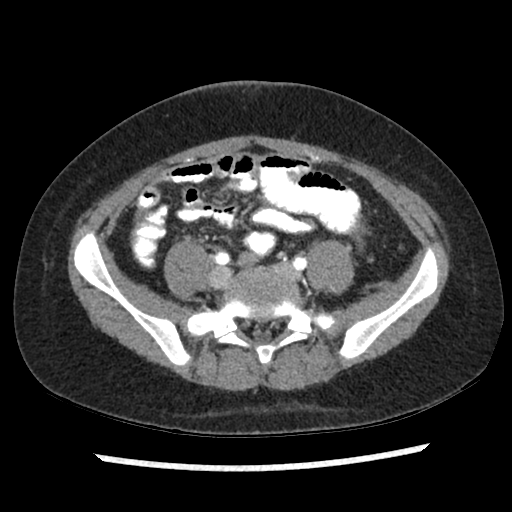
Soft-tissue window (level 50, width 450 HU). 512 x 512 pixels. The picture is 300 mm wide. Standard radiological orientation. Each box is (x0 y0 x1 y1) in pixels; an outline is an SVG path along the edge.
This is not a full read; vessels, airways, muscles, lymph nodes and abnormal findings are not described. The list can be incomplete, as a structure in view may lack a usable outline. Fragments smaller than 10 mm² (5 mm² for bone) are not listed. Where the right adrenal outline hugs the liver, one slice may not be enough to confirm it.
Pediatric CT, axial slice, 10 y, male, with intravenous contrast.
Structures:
The small intestine is at (130 184 168 271); outline M238 151L257 156L278 152L312 162L316 169L335 175L361 199L363 215L360 226L349 234L328 231L312 215L291 213L270 204L261 196L258 185L252 191L240 193L226 187L228 177L217 179L214 175L192 185L198 189L204 202L217 206L235 201L239 203L233 227L228 229L212 217L188 222L178 219L175 210L182 205L180 189L187 183L159 181L161 174L177 164Z; (236 229 277 268). Large intestine: (250 207 315 234). Skeleton at outline M89 233L95 238L111 280L125 299L142 313L166 319L174 325L181 345L189 356L185 363L179 365L172 362L153 336L125 307L114 297L89 282L80 273L74 262V253L79 242Z; outline M233 300H237L246 306H249L252 310L248 316L236 315L232 318L236 326L233 332L247 345L219 341V339L214 336V332L212 330L199 335L192 333L188 329V320L193 315L208 311L218 312L227 303Z; (256 345 275 363); outline M284 301L292 303L298 309L310 317L311 319L309 326L311 331L306 335V337L302 339H297L278 346L281 341L294 332L292 329L288 328L291 316L288 314L274 315V311L272 309L273 307L281 305Z; (314 315 333 329); outline M428 249L433 252L437 266L435 289L387 326L364 351L350 358L342 355L340 350L344 344L346 332L357 322L377 315L389 308L406 292L414 280Z. Outer skin contour: outline M233 80L301 83L347 96L414 135L462 183L477 207L491 241L501 283L503 313L486 364L458 393L422 411L370 427L276 437H206L135 425L88 411L51 393L31 372L16 338L14 284L28 222L46 189L87 146L131 115L180 92Z.